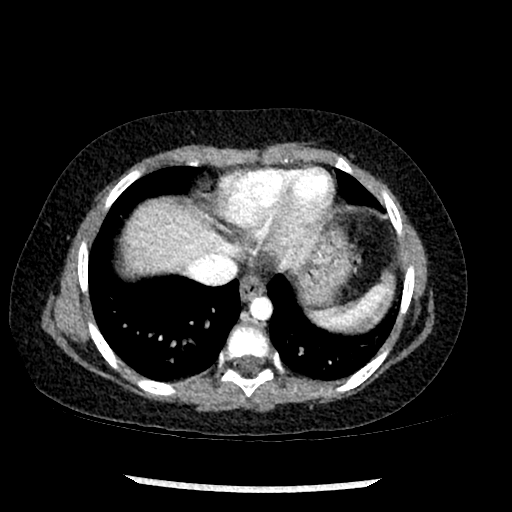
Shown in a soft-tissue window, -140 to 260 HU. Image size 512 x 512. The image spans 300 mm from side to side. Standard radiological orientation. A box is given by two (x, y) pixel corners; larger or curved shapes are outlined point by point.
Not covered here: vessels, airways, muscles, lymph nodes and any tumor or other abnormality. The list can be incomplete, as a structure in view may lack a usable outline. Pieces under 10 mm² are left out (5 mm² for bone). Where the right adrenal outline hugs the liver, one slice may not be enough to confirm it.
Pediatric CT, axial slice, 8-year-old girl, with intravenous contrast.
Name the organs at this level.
Right lung, liver, heart, esophagus, left lung, stomach and spleen.
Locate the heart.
Outline (311, 166) (321, 166) (330, 175) (335, 191) (333, 203) (311, 245) (293, 268) (289, 272) (272, 271) (253, 241) (210, 213) (208, 193) (217, 177) (227, 170).
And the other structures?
- Right lung: outline (175, 166) (196, 170) (180, 191) (142, 197) (118, 215) (107, 257) (111, 275) (126, 288) (144, 292) (152, 283) (174, 277) (211, 288) (235, 281) (239, 314) (209, 365) (203, 369) (191, 369) (184, 364) (184, 370) (177, 374) (155, 377) (144, 374) (125, 361) (104, 336) (92, 306) (88, 269) (92, 247) (120, 195) (137, 180) with a hole (206, 317) (211, 320) (208, 332) (203, 330) (202, 323) with a hole (174, 337) (178, 340) (191, 337) (198, 345) (187, 345) (184, 358) (178, 345) (170, 353) (166, 352) (164, 350) with a hole (171, 355) (176, 358) (173, 365) (163, 361)
- Liver: outline (165, 195) (180, 195) (194, 203) (221, 233) (243, 248) (244, 258) (239, 260) (221, 251) (209, 251) (173, 272) (148, 274) (132, 280) (123, 278) (115, 267) (115, 252) (128, 218) (141, 202)
- Esophagus: outline (247, 273) (259, 277) (266, 288) (266, 292) (249, 301) (243, 302) (241, 300) (240, 294) (240, 283) (242, 277)
- Left lung: outline (276, 277) (284, 279) (293, 301) (312, 326) (337, 339) (343, 346) (352, 348) (348, 351) (350, 356) (345, 358) (349, 366) (333, 376) (328, 376) (325, 366) (315, 371) (307, 365) (293, 368) (284, 361) (270, 336) (270, 321) (276, 307) (268, 294) (268, 286) with a hole (299, 345) (306, 347) (307, 354) (299, 358) (295, 353); outline (338, 171) (344, 172) (352, 178) (354, 178) (375, 199) (376, 205) (374, 206) (367, 203) (351, 203) (342, 194) (340, 190) (338, 178) (336, 176); (354, 348)-(371, 358)
- Stomach: outline (330, 219) (341, 219) (347, 226) (354, 264) (353, 273) (341, 300) (336, 305) (311, 308) (298, 299) (292, 277) (296, 266)
- Spleen: outline (387, 271) (393, 273) (393, 284) (389, 298) (378, 315) (363, 327) (352, 331) (333, 331) (318, 325) (306, 315) (307, 310) (333, 308) (354, 301) (375, 286)
- Skeleton: outline (83, 242) (85, 244) (85, 248) (87, 251) (87, 285) (85, 290) (83, 290) (80, 286) (77, 267) (78, 253) (80, 246); outline (90, 324) (92, 324) (96, 328) (108, 345) (116, 360) (116, 367) (112, 366) (98, 349) (89, 330); outline (133, 171) (137, 171) (139, 175) (106, 207) (106, 200) (110, 192) (123, 178); outline (143, 380) (167, 384) (174, 391) (166, 395) (154, 394) (146, 391) (138, 384) (140, 381); outline (267, 369) (272, 373) (272, 378) (261, 383) (249, 396) (246, 395) (245, 392) (232, 381) (222, 380) (222, 377) (228, 370) (232, 370) (244, 379) (253, 379) (256, 378) (261, 372); outline (239, 328) (251, 328) (257, 331) (265, 339) (267, 349) (264, 355) (257, 356) (251, 353) (232, 357) (229, 355) (228, 347) (230, 339) (234, 332); (274, 353)-(281, 369); (336, 158)-(351, 172); outline (384, 352) (386, 352) (386, 354) (381, 363) (361, 383) (355, 387) (343, 391) (339, 391) (337, 389) (344, 385) (355, 373); outline (383, 192) (385, 192) (389, 196) (397, 208) (402, 226) (400, 233) (395, 228) (390, 219) (383, 197); outline (411, 266) (414, 272) (414, 286) (409, 304) (406, 310) (402, 312) (401, 304) (404, 281) (408, 268)
- Outer skin contour: outline (259, 108) (322, 110) (358, 120) (400, 147) (429, 181) (457, 234) (467, 279) (461, 327) (440, 370) (413, 399) (394, 413) (363, 427) (336, 432) (275, 436) (184, 433) (91, 417) (49, 398) (37, 386) (22, 358) (10, 324) (9, 301) (20, 254) (44, 202) (64, 169) (93, 140) (138, 118) (181, 110)